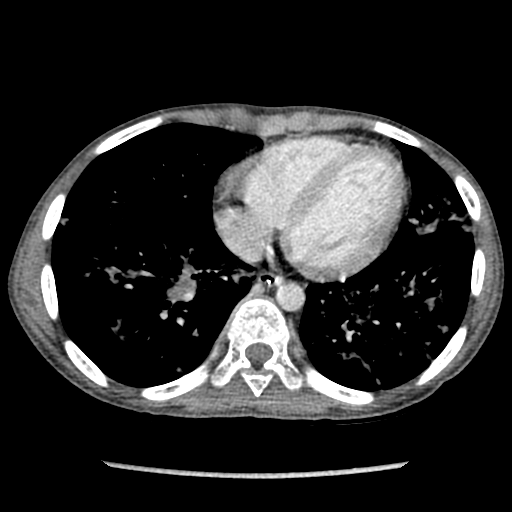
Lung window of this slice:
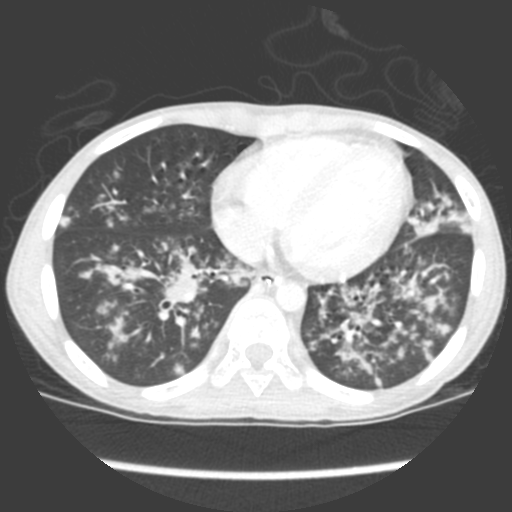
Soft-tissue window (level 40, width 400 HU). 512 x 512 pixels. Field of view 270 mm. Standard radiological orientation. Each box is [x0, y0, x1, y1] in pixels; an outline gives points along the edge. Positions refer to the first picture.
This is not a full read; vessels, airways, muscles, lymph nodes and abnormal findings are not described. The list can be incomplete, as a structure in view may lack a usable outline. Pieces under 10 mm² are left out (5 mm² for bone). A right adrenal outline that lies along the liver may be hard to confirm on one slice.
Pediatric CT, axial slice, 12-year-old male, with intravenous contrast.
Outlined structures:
[{"structure": "right lung", "location": ["outline 169,124 219,128 233,134 254,136 258,140 242,151 211,186 211,225 221,243 242,265 237,263 229,269 221,261 218,269 198,268 190,262 191,253 196,251 193,247 187,249 186,255 181,249 175,249 173,253 179,257 181,266 179,272 173,271 164,284 165,296 159,302 157,315 166,320 175,304 192,301 204,273 212,272 217,278 237,286 244,286 246,282 243,280 248,279 250,285 232,307 200,363 186,373 176,365 174,369 180,375 178,377 139,387 105,373 68,334 60,316 52,268 52,243 58,226 65,226 70,220 62,214 66,199 88,166 101,154 149,130 with a hole 99,263 116,265 121,269 141,267 163,277 159,280 137,278 132,281 134,288 125,290 120,283 111,283 104,272 95,268 with a hole 177,315 186,319 183,327 175,322 with a hole 117,317 123,320 121,331 128,337 125,342 119,342 109,328", "[162, 302, 168, 308]"]},
{"structure": "heart", "location": ["outline 310,134 352,136 382,144 398,157 407,180 405,207 388,243 363,268 333,281 306,279 282,269 256,266 245,261 223,242 212,213 216,185 231,166 270,142"]},
{"structure": "spinal canal", "location": ["[246, 343, 271, 363]"]},
{"structure": "esophagus", "location": ["[258, 271, 279, 287]"]},
{"structure": "left lung", "location": ["outline 405,220 419,237 432,234 442,222 456,222 471,235 473,257 465,311 457,328 434,357 428,352 432,343 429,340 423,342 429,363 410,379 386,389 356,389 343,385 316,368 302,342 300,322 306,304 306,289 311,284 345,284 384,253 with a hole 415,273 416,285 421,292 419,299 404,299 400,295 401,287 with a hole 375,283 380,285 380,289 369,298 369,289 with a hole 343,286 348,290 356,287 363,292 350,299 355,303 352,306 348,306 341,296 with a hole 441,288 444,302 437,301 429,312 421,302 430,295 436,295 with a hole 373,302 372,316 380,321 378,326 369,321 361,326 351,320 348,324 362,334 355,334 351,345 371,366 370,373 360,366 358,360 343,360 336,352 344,348 345,341 339,325 351,311 363,316 367,305 with a hole 438,323 444,323 450,329 443,334 435,327", "outline 398,143 420,150 447,175 463,203 464,208 462,211 451,210 444,217 438,210 437,214 429,221 422,220 416,215 412,217 408,215 413,203 412,179 404,165 402,150 397,145"]},
{"structure": "bones", "location": ["[41, 265, 57, 318]", "outline 59,195 63,196 63,205 59,219 52,234 48,238 44,238 42,235 42,227 46,213 51,203", "outline 68,341 73,343 99,369 105,378 105,385 101,385 92,380 75,365 68,355 65,347 65,344", "outline 155,118 159,118 161,120 154,126 130,137 109,149 101,152 96,151 96,149 105,140 114,134 141,122", "outline 202,366 204,367 202,371 205,372 206,377 201,383 184,393 164,400 153,400 143,395 143,392 148,388 160,386 177,380", "outline 254,299 267,300 281,314 289,335 286,353 293,367 300,374 301,382 298,387 288,387 277,372 264,367 273,355 273,350 269,344 262,341 251,343 245,348 244,354 250,363 249,367 238,368 229,380 220,386 211,382 211,374 230,348 228,333 236,312 244,303", "outline 243,373 247,375 271,375 271,377 263,390 257,396 254,394 242,375", "outline 311,370 315,371 336,384 353,390 368,393 372,399 369,402 363,404 351,404 330,397 314,388 308,382 307,373", "outline 377,122 387,124 411,135 418,141 419,144 414,145 406,143 377,131 374,128", "outline 461,328 465,329 465,336 456,354 433,377 423,383 418,383 433,361 444,350 453,336", "outline 458,176 462,177 473,188 478,197 480,213 477,219 474,219 469,213 458,190 456,185 456,178", "[471, 250, 485, 295]"]},
{"structure": "skin surface", "location": ["outline 209,103 309,105 378,115 441,147 471,174 495,220 504,262 504,283 491,330 476,354 457,374 413,405 365,419 176,418 104,403 72,384 42,356 20,325 8,295 12,258 35,205 70,162 110,130 161,110"]}]